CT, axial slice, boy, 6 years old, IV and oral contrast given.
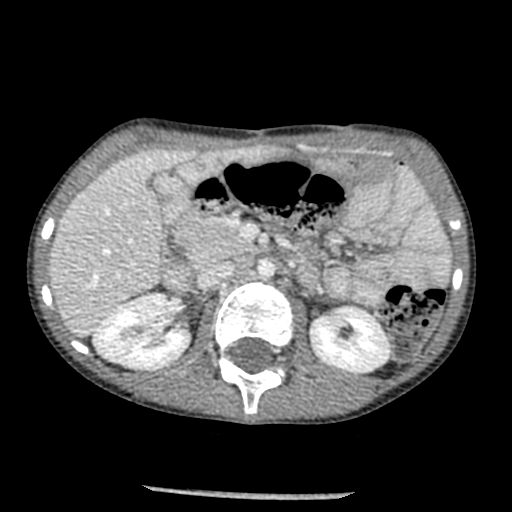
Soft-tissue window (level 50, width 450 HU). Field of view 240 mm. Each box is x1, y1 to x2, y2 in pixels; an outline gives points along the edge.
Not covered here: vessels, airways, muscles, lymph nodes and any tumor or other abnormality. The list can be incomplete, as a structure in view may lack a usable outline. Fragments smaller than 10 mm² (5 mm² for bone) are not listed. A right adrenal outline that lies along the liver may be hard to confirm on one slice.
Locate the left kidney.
Outline [341, 305, 365, 310, 380, 325, 389, 343, 390, 353, 379, 367, 359, 373, 327, 364, 314, 354, 310, 339, 312, 321, 321, 313].
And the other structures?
Liver: outline [149, 148, 199, 149, 191, 158, 162, 169, 147, 180, 155, 191, 162, 215, 160, 281, 117, 304, 89, 334, 75, 336, 62, 322, 50, 284, 49, 258, 55, 230, 68, 204, 85, 185, 119, 159]
Right kidney: outline [153, 292, 165, 294, 168, 305, 166, 313, 148, 327, 147, 331, 153, 335, 174, 327, 185, 328, 190, 333, 190, 339, 184, 351, 171, 363, 147, 370, 118, 365, 104, 359, 92, 342, 95, 329, 121, 305]
Small bowel: outline [262, 143, 280, 144, 295, 149, 308, 161, 293, 156, 254, 161, 237, 159, 226, 161, 213, 172, 193, 182, 188, 196, 191, 206, 188, 212, 172, 222, 165, 220, 162, 202, 156, 187, 150, 180, 151, 177, 191, 161, 206, 149]; outline [391, 156, 404, 160, 413, 169, 443, 222, 454, 253, 449, 283, 446, 286, 415, 288, 410, 281, 392, 281, 383, 289, 377, 311, 354, 301, 310, 295, 298, 276, 304, 264, 308, 262, 318, 268, 342, 266, 392, 249, 350, 240, 332, 225, 345, 212, 352, 189, 382, 176, 387, 169, 387, 158]
Duodenum: outline [169, 225, 174, 226, 170, 236, 171, 242, 174, 247, 186, 258, 194, 276, 195, 282, 193, 289, 182, 296, 175, 295, 168, 291, 164, 286, 162, 279, 162, 241, 165, 230]; x1=289 y1=252 x2=305 y2=263
Pancreas: outline [192, 214, 206, 215, 231, 225, 246, 243, 262, 253, 260, 255, 245, 253, 220, 259, 199, 269, 193, 264, 190, 256, 173, 242, 178, 222]
Large bowel: outline [272, 160, 302, 162, 340, 182, 347, 191, 341, 212, 316, 233, 297, 233, 241, 207, 197, 210, 194, 206, 191, 194, 201, 179, 214, 175, 229, 163, 249, 165]; outline [400, 283, 409, 285, 417, 292, 430, 288, 442, 288, 447, 292, 443, 313, 429, 340, 419, 354, 405, 364, 394, 359, 392, 342, 382, 318, 382, 305, 387, 288]
Vertebral canal: outline [243, 337, 256, 337, 267, 340, 275, 351, 272, 360, 261, 369, 256, 371, 246, 370, 237, 364, 231, 355, 231, 350, 234, 344, 240, 338]
Stomach: outline [317, 154, 378, 156, 383, 161, 383, 169, 373, 179, 353, 185, 344, 181, 317, 161, 315, 159]
Bone: x1=41 y1=218 x2=54 y2=239; x1=41 y1=285 x2=51 y2=305; x1=71 y1=340 x2=88 y2=353; outline [251, 282, 270, 285, 287, 300, 292, 315, 291, 336, 285, 344, 278, 346, 261, 337, 245, 335, 228, 344, 222, 351, 216, 340, 213, 326, 217, 319, 217, 311, 226, 298, 244, 284]; outline [222, 357, 251, 375, 264, 370, 271, 370, 275, 373, 278, 369, 282, 370, 283, 375, 280, 377, 281, 382, 275, 387, 264, 390, 260, 394, 256, 411, 254, 413, 245, 412, 242, 393, 238, 385, 232, 382, 227, 382, 222, 377, 219, 364, 219, 360]; x1=452 y1=223 x2=458 y2=227; x1=452 y1=269 x2=462 y2=289
Body surface (skin): outline [146, 117, 234, 128, 374, 123, 404, 128, 424, 137, 441, 155, 459, 187, 470, 216, 475, 244, 473, 300, 463, 332, 450, 354, 423, 381, 389, 403, 359, 417, 324, 425, 243, 425, 173, 415, 119, 397, 81, 375, 50, 343, 32, 309, 26, 275, 30, 235, 44, 201, 74, 161, 112, 128]